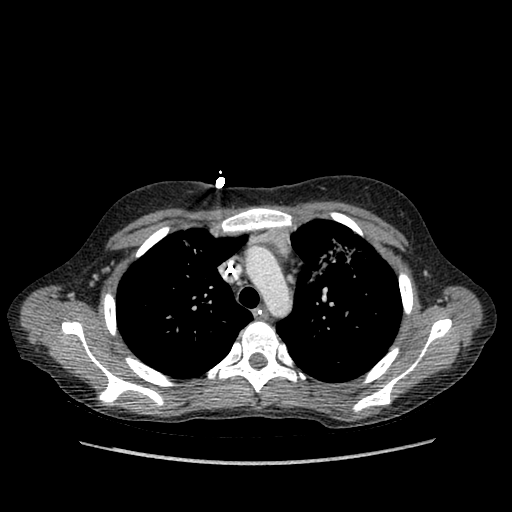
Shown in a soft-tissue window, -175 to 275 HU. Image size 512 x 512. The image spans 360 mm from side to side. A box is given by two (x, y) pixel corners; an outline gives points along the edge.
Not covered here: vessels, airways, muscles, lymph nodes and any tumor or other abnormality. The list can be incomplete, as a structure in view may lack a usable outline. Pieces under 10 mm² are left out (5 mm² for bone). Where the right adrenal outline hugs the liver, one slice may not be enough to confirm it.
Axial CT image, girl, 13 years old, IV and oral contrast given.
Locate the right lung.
Outline (190, 228) (203, 229) (218, 239) (245, 237) (244, 243) (217, 267) (217, 271) (236, 297) (243, 289) (252, 288) (259, 300) (249, 310) (251, 320) (238, 332) (223, 358) (198, 376) (178, 378) (148, 365) (129, 348) (118, 329) (116, 295) (123, 275) (134, 262) (168, 235).
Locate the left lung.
Outline (314, 220) (341, 224) (365, 241) (393, 272) (401, 300) (399, 326) (387, 350) (366, 371) (345, 381) (323, 381) (304, 371) (294, 361) (276, 330) (278, 323) (292, 312) (296, 284) (306, 265) (292, 246) (291, 237) with a hole (331, 237) (348, 246) (357, 245) (363, 251) (355, 254) (349, 264) (342, 260) (331, 264) (315, 282) (308, 284) (311, 270) with a hole (325, 285) (328, 287) (328, 300) (335, 304) (332, 307) (320, 299).
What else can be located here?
Spinal canal: (249, 353)-(266, 368)
Esophagus: (253, 306)-(268, 320)
Bones: outline (66, 321) (75, 321) (81, 325) (84, 339) (89, 351) (110, 373) (124, 381) (152, 389) (161, 397) (163, 403) (161, 405) (158, 405) (149, 396) (132, 389) (123, 391) (112, 401) (106, 402) (100, 399) (101, 393) (107, 388) (107, 376) (91, 360) (80, 338) (75, 334) (65, 334) (63, 332) (61, 326) (62, 323); (104, 295)-(115, 334); outline (127, 358) (136, 360) (158, 372) (170, 385) (160, 386) (140, 377) (130, 367) (127, 362); outline (162, 228) (167, 228) (167, 233) (142, 254) (137, 256) (136, 252) (142, 244) (151, 235); outline (255, 322) (263, 322) (268, 325) (273, 330) (277, 341) (285, 346) (290, 363) (286, 364) (278, 357) (277, 349) (275, 351) (275, 360) (280, 366) (295, 373) (295, 381) (283, 376) (272, 377) (257, 391) (241, 375) (224, 378) (219, 376) (218, 370) (210, 378) (208, 376) (210, 371) (227, 356) (235, 343) (242, 344) (242, 334) (249, 325) with a hole (256, 351) (262, 353) (268, 361) (267, 365) (259, 371) (252, 368) (248, 363) (248, 358); (222, 208)-(291, 231); outline (333, 213) (340, 213) (348, 217) (358, 226) (362, 232) (360, 234) (349, 226) (335, 220) (331, 215); outline (416, 361) (417, 363) (413, 369) (401, 377) (393, 385) (389, 393) (390, 401) (388, 403) (369, 405) (358, 410) (355, 410) (353, 408) (360, 400) (379, 391) (387, 383) (405, 372); outline (393, 349) (396, 349) (398, 352) (387, 369) (378, 378) (371, 381) (367, 381) (366, 380) (368, 375) (372, 369); (399, 275)-(413, 312); outline (440, 319) (449, 319) (451, 321) (450, 328) (443, 336) (437, 337) (432, 340) (420, 357) (420, 354) (428, 340) (433, 324)
Skin surface: outline (336, 175) (371, 178) (402, 193) (420, 214) (441, 253) (479, 285) (493, 304) (495, 326) (472, 366) (455, 383) (415, 409) (380, 423) (342, 429) (293, 417) (193, 419) (178, 423) (127, 421) (104, 415) (76, 401) (20, 352) (10, 326) (9, 312) (14, 299) (31, 283) (71, 258) (109, 208) (126, 194) (149, 184) (176, 180) (204, 182) (225, 190) (230, 187) (280, 186)